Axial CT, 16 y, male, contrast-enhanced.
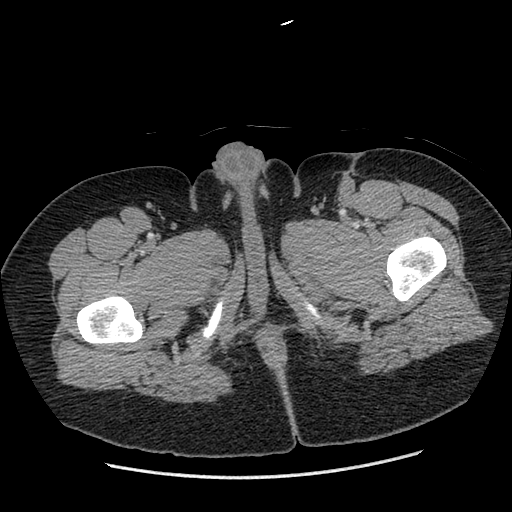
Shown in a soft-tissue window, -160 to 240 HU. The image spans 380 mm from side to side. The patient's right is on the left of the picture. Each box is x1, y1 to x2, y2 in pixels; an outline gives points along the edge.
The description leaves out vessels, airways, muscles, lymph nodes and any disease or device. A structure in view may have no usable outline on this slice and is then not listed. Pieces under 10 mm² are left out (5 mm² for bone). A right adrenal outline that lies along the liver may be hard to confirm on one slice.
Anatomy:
The upper right femur is at x1=78 y1=296 x2=141 y2=342. The upper left femur is at x1=387 y1=238 x2=445 y2=301. Remaining bones at outline [219, 304, 221, 305, 221, 312, 217, 324, 212, 332, 209, 335, 206, 335, 204, 332, 208, 326, 216, 307]. Body surface (skin): outline [232, 142, 252, 146, 290, 166, 328, 152, 361, 152, 375, 148, 413, 150, 432, 156, 456, 170, 491, 203, 510, 227, 510, 293, 487, 363, 475, 386, 458, 407, 428, 423, 374, 441, 324, 447, 299, 446, 275, 455, 223, 458, 178, 457, 117, 447, 72, 429, 53, 411, 24, 363, 2, 297, 0, 268, 11, 249, 32, 220, 52, 200, 83, 180, 142, 166, 163, 166, 195, 176, 211, 164, 221, 148].